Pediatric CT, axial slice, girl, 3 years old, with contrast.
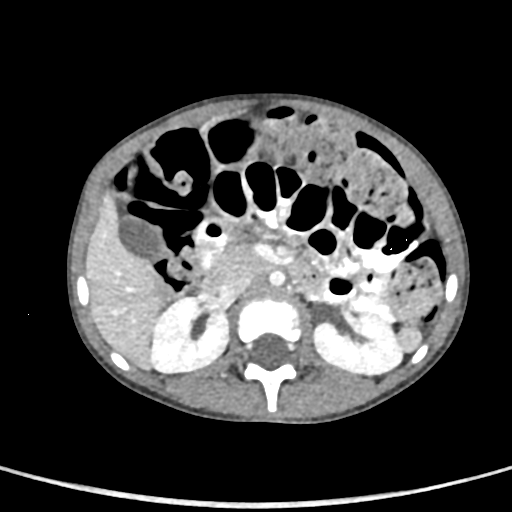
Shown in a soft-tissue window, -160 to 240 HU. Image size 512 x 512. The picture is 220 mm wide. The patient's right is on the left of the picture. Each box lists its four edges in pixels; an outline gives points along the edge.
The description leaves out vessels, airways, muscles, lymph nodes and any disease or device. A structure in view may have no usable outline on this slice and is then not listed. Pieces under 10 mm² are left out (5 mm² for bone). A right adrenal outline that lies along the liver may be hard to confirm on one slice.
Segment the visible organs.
- Spinal canal: left=253, top=332, right=287, bottom=369
- Liver: outline (105, 190) (117, 215) (115, 240) (131, 258) (147, 266) (161, 303) (150, 329) (151, 368) (148, 371) (116, 351) (103, 338) (92, 316) (85, 258)
- Gallbladder: left=116, top=215, right=163, bottom=261
- Spleen: left=399, top=325, right=421, bottom=353
- Stomach: left=205, top=114, right=261, bottom=167
- Pancreas: left=221, top=243, right=253, bottom=262
- Duodenum: outline (254, 253) (279, 265) (288, 265) (299, 258) (305, 259) (317, 267) (322, 276) (321, 283) (313, 289) (301, 290) (278, 268) (242, 275) (213, 290) (207, 290) (202, 287) (204, 278) (218, 262) (222, 264) (232, 264) (246, 260)
- Small intestine: outline (249, 158) (289, 166) (312, 184) (334, 182) (360, 207) (385, 222) (399, 228) (417, 227) (416, 245) (396, 261) (388, 277) (389, 306) (395, 323) (367, 311) (354, 312) (339, 305) (308, 300) (306, 294) (321, 286) (324, 275) (297, 245) (277, 241) (233, 241) (225, 246) (208, 270) (201, 273) (200, 227) (207, 212) (214, 173) (218, 169) (233, 168)
- Large intestine: outline (183, 124) (199, 126) (212, 169) (205, 213) (198, 228) (197, 282) (189, 293) (165, 307) (148, 265) (163, 254) (164, 235) (155, 225) (137, 215) (127, 213) (119, 216) (109, 182) (115, 168) (130, 153) (163, 131); outline (266, 105) (293, 106) (358, 128) (381, 140) (396, 155) (425, 208) (447, 263) (441, 307) (425, 338) (416, 325) (400, 324) (396, 320) (389, 293) (392, 270) (418, 245) (419, 228) (416, 225) (401, 227) (386, 221) (360, 205) (335, 181) (315, 183) (290, 165) (256, 157) (254, 153) (263, 135) (254, 112)
- Right kidney: outline (186, 296) (195, 297) (199, 303) (199, 313) (191, 328) (190, 337) (194, 339) (204, 333) (206, 321) (213, 312) (223, 312) (228, 319) (228, 342) (222, 353) (203, 367) (182, 373) (163, 373) (152, 363) (153, 328) (167, 308)
- Left kidney: outline (361, 314) (369, 314) (383, 321) (391, 329) (401, 348) (400, 362) (388, 371) (376, 375) (348, 371) (330, 364) (316, 350) (313, 331) (322, 322) (333, 324) (351, 340) (366, 342) (367, 339) (352, 324) (353, 320)
- Bones: left=78, top=280, right=87, bottom=301; left=113, top=355, right=126, bottom=367; left=239, top=300, right=298, bottom=341; outline (252, 364) (270, 371) (275, 370) (281, 366) (288, 365) (294, 371) (294, 374) (291, 377) (283, 380) (279, 385) (275, 406) (272, 409) (268, 405) (266, 392) (263, 385) (258, 380) (251, 379) (246, 375) (246, 369); left=415, top=348, right=425, bottom=360; left=446, top=278, right=457, bottom=298
- Skin surface: outline (246, 92) (315, 96) (362, 112) (408, 142) (433, 167) (461, 221) (467, 246) (469, 289) (463, 317) (453, 340) (445, 352) (408, 387) (378, 405) (348, 417) (323, 423) (288, 425) (224, 421) (179, 411) (141, 395) (115, 379) (88, 350) (72, 317) (66, 287) (68, 240) (80, 193) (98, 161) (133, 132) (185, 106) (216, 96)